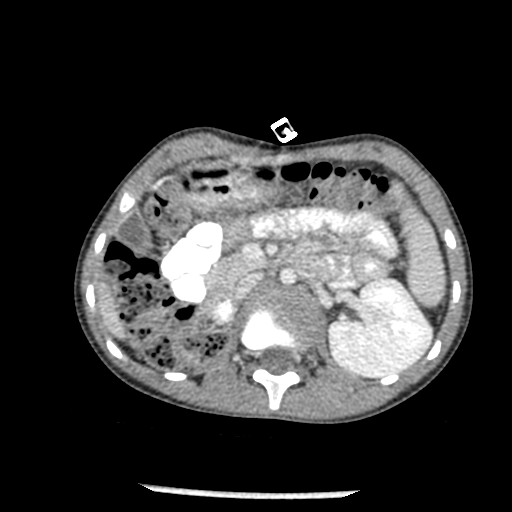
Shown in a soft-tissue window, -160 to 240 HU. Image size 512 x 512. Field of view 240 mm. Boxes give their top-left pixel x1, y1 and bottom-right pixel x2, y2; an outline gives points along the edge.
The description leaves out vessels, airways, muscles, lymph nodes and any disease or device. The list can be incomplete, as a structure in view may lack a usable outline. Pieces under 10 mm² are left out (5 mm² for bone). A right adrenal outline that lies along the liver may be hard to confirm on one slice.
CT, axial slice, girl aged 7, IV and oral contrast given.
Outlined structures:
| Structure | Location |
|---|---|
| Spinal canal | x1=261 y1=346 x2=293 y2=375 |
| Liver | outline [99, 281, 103, 281, 107, 285, 113, 305, 122, 327, 123, 337, 120, 337, 113, 333, 104, 323, 98, 294]; x1=233 y1=155 x2=288 y2=164 |
| Gallbladder | x1=114 y1=207 x2=150 y2=252 |
| Spleen | outline [396, 183, 401, 185, 411, 203, 429, 223, 437, 243, 445, 276, 445, 288, 440, 301, 433, 306, 422, 304, 412, 292, 409, 284, 409, 259, 402, 219, 396, 201] |
| Stomach | outline [203, 160, 222, 161, 234, 166, 252, 183, 267, 187, 272, 195, 258, 203, 229, 211, 202, 211, 171, 196, 167, 189, 168, 179, 186, 166] |
| Pancreas | x1=207 y1=253 x2=252 y2=288 |
| Duodenum | x1=203 y1=292 x2=237 y2=323; x1=290 y1=256 x2=320 y2=275 |
| Small intestine | outline [277, 206, 332, 208, 373, 214, 392, 229, 400, 251, 388, 261, 385, 274, 370, 277, 354, 288, 329, 288, 322, 284, 325, 257, 343, 244, 336, 233, 323, 230, 283, 242, 243, 241, 228, 247, 208, 268, 205, 274, 207, 292, 202, 299, 176, 296, 174, 284, 160, 269, 173, 247, 199, 219, 210, 214, 241, 214] |
| Large intestine | outline [163, 182, 165, 194, 188, 207, 192, 216, 183, 234, 161, 259, 158, 271, 171, 284, 176, 300, 197, 303, 198, 322, 202, 328, 233, 330, 229, 349, 214, 371, 194, 373, 184, 369, 162, 369, 145, 362, 126, 340, 114, 288, 102, 274, 101, 254, 107, 240, 122, 242, 142, 255, 152, 251, 152, 235, 142, 208, 147, 197]; outline [322, 159, 336, 164, 364, 163, 384, 172, 391, 178, 391, 191, 377, 207, 367, 210, 307, 206, 304, 204, 305, 189, 301, 185, 264, 183, 256, 180, 250, 173, 252, 168, 276, 167, 292, 162, 314, 163] |
| Left kidney | outline [383, 278, 397, 281, 407, 291, 431, 328, 431, 340, 423, 354, 402, 371, 380, 377, 358, 375, 343, 367, 332, 355, 329, 327, 333, 322, 361, 320, 365, 316, 360, 300, 362, 288] |
| Skeleton | x1=86 y1=285 x2=94 y2=308; x1=94 y1=233 x2=105 y2=253; x1=106 y1=340 x2=122 y2=358; x1=120 y1=193 x2=134 y2=212; x1=165 y1=372 x2=185 y2=380; x1=242 y1=310 x2=293 y2=349; outline [258, 369, 263, 369, 272, 375, 282, 375, 288, 371, 292, 371, 299, 377, 299, 380, 296, 383, 291, 384, 285, 389, 279, 401, 279, 405, 276, 409, 272, 409, 269, 406, 269, 396, 265, 386, 253, 378, 254, 372]; x1=381 y1=374 x2=398 y2=384; x1=427 y1=340 x2=440 y2=359; x1=444 y1=229 x2=455 y2=248; x1=453 y1=281 x2=460 y2=302 |
| Outer skin contour | outline [191, 126, 221, 128, 264, 138, 276, 145, 301, 145, 360, 133, 376, 134, 399, 143, 424, 165, 447, 195, 459, 219, 469, 249, 473, 283, 471, 311, 461, 341, 445, 366, 428, 384, 376, 415, 341, 424, 309, 424, 230, 417, 179, 407, 133, 388, 105, 365, 84, 334, 76, 312, 74, 278, 82, 244, 102, 206, 134, 165, 161, 140] |